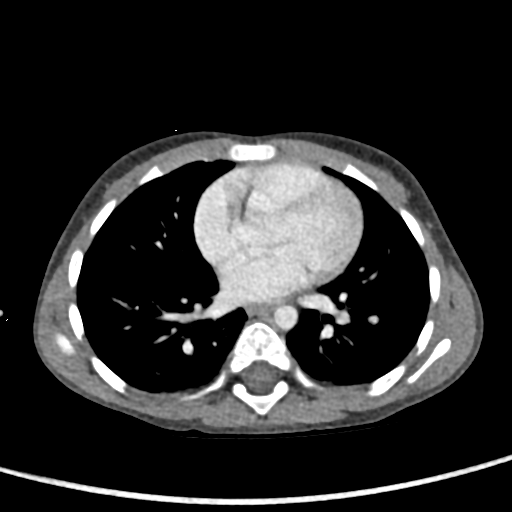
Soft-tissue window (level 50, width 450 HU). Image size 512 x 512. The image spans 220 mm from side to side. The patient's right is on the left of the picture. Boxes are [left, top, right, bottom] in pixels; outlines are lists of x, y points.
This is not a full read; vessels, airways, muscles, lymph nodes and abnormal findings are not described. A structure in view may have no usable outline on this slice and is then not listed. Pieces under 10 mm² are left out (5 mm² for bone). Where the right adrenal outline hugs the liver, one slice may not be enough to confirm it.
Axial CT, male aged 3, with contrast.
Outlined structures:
The spinal canal is at [246, 364, 274, 391]. Right lung at outline 219,160 231,165 204,187 195,202 191,220 193,241 215,277 217,290 207,297 206,304 203,299 194,301 188,311 168,311 150,298 159,313 147,320 172,324 151,343 156,346 177,336 181,352 191,358 196,348 186,330 206,321 215,323 239,310 245,317 217,370 206,381 157,390 133,385 100,358 86,334 78,306 78,281 84,257 110,215 139,188 188,164 211,164 with a hole 109,295 131,305 137,303 140,309 136,313 126,312. Left lung: outline 346,177 372,190 403,221 425,261 429,298 417,338 390,369 372,379 341,383 332,377 317,377 309,373 288,346 288,335 306,317 305,313 312,310 321,325 317,334 317,352 332,366 334,361 322,344 325,340 333,339 338,345 344,340 352,348 355,345 349,336 336,331 337,327 349,326 353,321 353,308 347,303 349,293 341,289 334,297 322,290 346,272 364,237 364,206 360,196 343,179 with a hole 376,267 380,270 378,276 363,286 359,281 with a hole 369,313 376,313 381,318 380,323 376,326 367,323 365,317. The heart is at outline 276,163 307,166 348,188 359,204 362,220 360,239 347,264 327,281 274,300 238,299 223,290 214,267 198,246 194,227 197,207 208,187 224,174 245,166. Esophagus: [244, 301, 279, 319]. Bones: [57, 336, 72, 352]; [68, 250, 82, 286]; [69, 304, 83, 339]; outline 112,200 115,201 113,208 104,221 98,225 91,233 90,228 92,222 104,206; [92, 358, 124, 391]; [142, 168, 160, 182]; outline 222,374 224,377 222,383 219,386 202,397 199,397 197,395 199,391 213,385; [230, 145, 274, 160]; [230, 322, 289, 371]; outline 282,381 287,386 286,392 263,414 258,413 252,406 234,393 234,386 236,384 241,384 245,388 246,392 252,396 266,396 271,394 275,386; [294, 367, 313, 386]; outline 349,164 372,181 377,188 375,189 359,179 344,173 343,171; [369, 366, 404, 395]; [401, 210, 424, 244]; outline 446,338 450,341 450,346 448,350 435,359 414,381 409,382 408,379 426,362 435,347; [417, 321, 433, 353]; [430, 267, 440, 301]. Skin surface at outline 204,131 236,134 323,132 368,144 401,163 429,199 479,300 481,340 464,372 435,395 381,420 354,427 272,438 223,438 165,429 97,404 61,382 38,353 33,322 46,268 66,225 91,186 122,156 155,140.